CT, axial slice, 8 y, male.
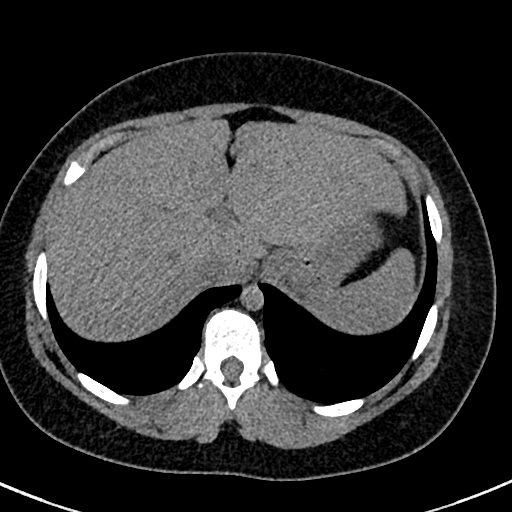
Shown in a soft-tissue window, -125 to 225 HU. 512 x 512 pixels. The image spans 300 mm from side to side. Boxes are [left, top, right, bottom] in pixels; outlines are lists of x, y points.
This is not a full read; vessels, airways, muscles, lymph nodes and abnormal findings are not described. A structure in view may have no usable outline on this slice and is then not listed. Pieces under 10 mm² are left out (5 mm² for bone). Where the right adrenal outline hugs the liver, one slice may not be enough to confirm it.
On this slice:
The spinal canal is at [221, 357, 242, 381]. Right lung at outline 224,286 238,286 240,291 205,316 199,348 187,372 176,383 154,393 115,391 81,371 62,350 48,314 49,295 65,327 78,338 98,344 120,344 161,330 203,292. Left lung at outline 425,221 435,245 435,288 415,346 401,368 374,391 344,401 315,401 288,388 278,376 266,348 264,292 260,286 272,286 338,334 361,337 389,332 408,317 426,279 428,244. Liver: outline 208,119 224,119 232,131 248,121 281,122 320,128 364,142 379,152 399,176 407,202 405,214 380,208 369,209 344,217 302,241 277,245 261,258 246,280 202,289 162,325 148,333 118,341 97,341 78,334 67,325 58,310 47,266 50,229 66,194 103,157 124,144 164,128. Spleen at outline 401,248 408,250 413,258 414,290 407,311 393,325 372,333 352,333 326,323 306,306 305,302 310,298 371,275 393,252. Stomach: outline 363,213 369,213 376,219 382,234 382,244 367,254 333,287 302,298 282,280 262,269 265,258 272,251 301,245 340,222. The skeleton is at [33, 254, 46, 317]; [64, 162, 84, 184]; outline 79,374 83,374 89,377 119,396 125,398 127,401 125,403 116,404 101,398 83,385 78,377; outline 196,357 203,365 203,369 193,383 182,389 179,387 179,385 192,367 194,359; outline 225,310 233,310 248,316 254,322 259,336 260,364 256,371 258,379 240,394 232,409 221,389 204,376 207,371 204,360 206,327 212,317 with a hole 230,355 236,356 244,365 239,377 241,383 234,388 221,384 224,377 220,371 220,362; [264, 362, 277, 383]; [314, 400, 362, 416]; outline 433,306 435,306 436,309 436,322 433,331 424,348 415,358 413,355 418,340 428,313; outline 429,196 436,207 441,222 441,236 438,241 435,238 430,225 426,201. Outer skin contour at outline 233,51 306,56 395,88 418,105 440,130 475,196 487,230 495,269 496,307 491,345 479,375 455,417 434,440 403,459 366,471 300,481 137,469 92,457 55,440 27,417 1,380 0,217 1,209 27,168 67,121 119,81 180,58.